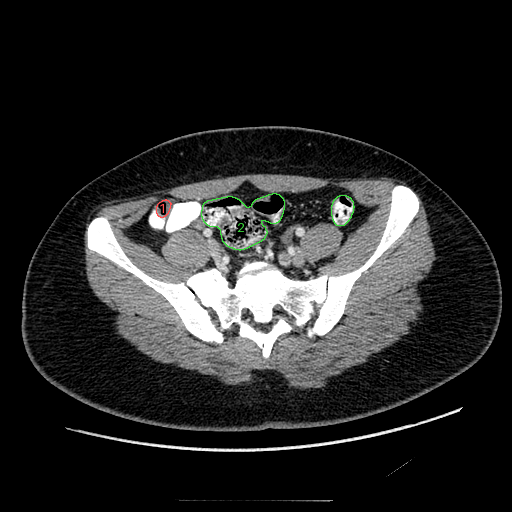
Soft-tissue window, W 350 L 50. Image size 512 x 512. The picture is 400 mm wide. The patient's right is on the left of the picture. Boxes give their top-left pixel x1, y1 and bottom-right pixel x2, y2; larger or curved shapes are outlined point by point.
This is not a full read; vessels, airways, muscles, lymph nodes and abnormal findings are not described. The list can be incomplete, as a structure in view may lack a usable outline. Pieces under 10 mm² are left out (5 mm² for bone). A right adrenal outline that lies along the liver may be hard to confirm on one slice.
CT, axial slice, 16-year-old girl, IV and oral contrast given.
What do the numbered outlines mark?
1: gonad (ovary)
2: large intestine
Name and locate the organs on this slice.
| Label | Position |
|---|---|
| Small intestine | outline [189, 200, 197, 202, 200, 211, 194, 220, 181, 229, 172, 232, 165, 232, 153, 227, 149, 223, 149, 217, 151, 214, 155, 215, 159, 219, 165, 219, 169, 215, 175, 202] |
| Gonad (ovary) | x1=156 y1=199 x2=171 y2=217 |
| Large intestine | outline [272, 193, 279, 194, 284, 200, 282, 216, 276, 223, 262, 220, 261, 222, 267, 231, 264, 239, 247, 248, 239, 250, 227, 246, 222, 241, 220, 230, 216, 226, 207, 225, 202, 219, 202, 205, 207, 200, 232, 196, 248, 207, 255, 199]; x1=331 y1=195 x2=354 y2=225 |
| Bones | outline [100, 217, 107, 221, 122, 251, 140, 271, 165, 283, 183, 283, 193, 294, 194, 299, 207, 312, 209, 320, 221, 334, 221, 342, 205, 341, 194, 335, 186, 328, 175, 308, 159, 292, 130, 271, 88, 247, 87, 231, 89, 225]; outline [398, 186, 408, 188, 415, 195, 418, 201, 416, 213, 400, 236, 353, 283, 343, 313, 323, 335, 313, 329, 323, 305, 314, 299, 309, 302, 309, 318, 300, 325, 296, 317, 279, 303, 273, 305, 267, 321, 257, 321, 252, 311, 243, 307, 240, 322, 256, 332, 268, 334, 281, 319, 290, 327, 275, 339, 269, 355, 265, 357, 263, 344, 260, 347, 252, 339, 241, 336, 241, 324, 237, 321, 223, 327, 217, 312, 204, 305, 187, 284, 193, 275, 212, 269, 221, 274, 230, 289, 246, 274, 255, 276, 272, 269, 300, 282, 353, 272, 377, 249, 389, 217, 392, 192]; x1=240 y1=262 x2=265 y2=273 |
| Skin surface | outline [250, 126, 309, 128, 371, 144, 417, 168, 462, 209, 486, 241, 501, 285, 501, 314, 495, 335, 473, 365, 423, 397, 367, 419, 317, 429, 268, 429, 251, 433, 176, 431, 127, 421, 79, 403, 39, 373, 22, 339, 22, 294, 34, 252, 65, 204, 97, 177, 158, 144, 205, 130] |